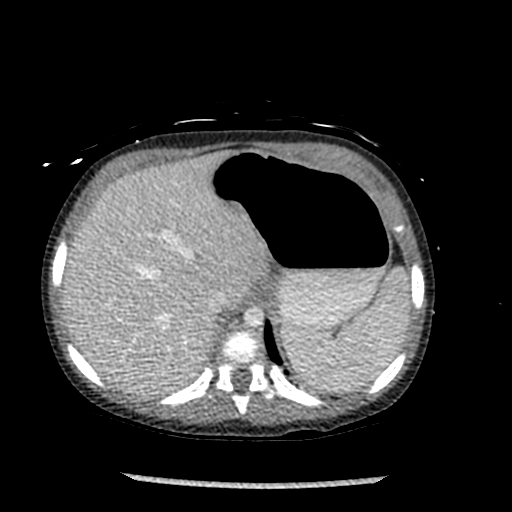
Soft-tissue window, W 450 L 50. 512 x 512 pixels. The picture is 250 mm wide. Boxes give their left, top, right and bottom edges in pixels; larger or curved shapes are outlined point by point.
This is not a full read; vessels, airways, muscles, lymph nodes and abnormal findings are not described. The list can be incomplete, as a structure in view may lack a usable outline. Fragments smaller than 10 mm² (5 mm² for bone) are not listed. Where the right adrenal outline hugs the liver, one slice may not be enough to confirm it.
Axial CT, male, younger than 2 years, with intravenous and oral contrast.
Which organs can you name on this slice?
Spinal canal, left lung, liver, spleen and stomach.
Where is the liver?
Outline (221, 150) (228, 153) (211, 168) (209, 189) (216, 200) (245, 218) (267, 256) (268, 271) (238, 303) (216, 312) (207, 356) (198, 374) (188, 384) (156, 398) (126, 395) (107, 382) (83, 357) (66, 330) (61, 296) (70, 245) (102, 192) (120, 176); 81.0 cm².
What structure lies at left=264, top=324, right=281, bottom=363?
Left lung.
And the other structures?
- Spinal canal: left=228, top=364, right=252, bottom=390
- Spleen: outline (396, 264) (403, 266) (407, 273) (410, 317) (405, 338) (395, 357) (357, 391) (336, 395) (320, 393) (309, 387) (288, 360) (280, 327) (295, 333) (318, 334) (342, 326) (372, 304) (386, 275); 20.3 cm²
- Stomach: outline (242, 150) (260, 150) (343, 172) (360, 182) (373, 197) (389, 228) (392, 253) (373, 297) (356, 315) (327, 330) (294, 331) (282, 325) (272, 306) (255, 297) (257, 284) (272, 270) (268, 251) (246, 216) (217, 198) (210, 187) (210, 175) (217, 163); 50.8 cm²
- Bones: left=52, top=242, right=66, bottom=285; outline (69, 345) (71, 345) (93, 369) (102, 385) (95, 383) (81, 372) (70, 357) (70, 353) (68, 350); outline (205, 368) (209, 368) (211, 370) (212, 375) (203, 395) (185, 401) (183, 403) (174, 405) (161, 403) (162, 400) (168, 396) (192, 384) (202, 374); left=216, top=364, right=232, bottom=391; left=224, top=332, right=256, bottom=361; left=232, top=395, right=249, bottom=413; left=249, top=364, right=268, bottom=391; outline (273, 366) (276, 366) (280, 370) (285, 379) (290, 384) (299, 390) (303, 390) (307, 394) (319, 400) (321, 403) (316, 405) (305, 405) (276, 393) (277, 390) (274, 386) (274, 381) (270, 375) (270, 371); outline (402, 354) (404, 356) (403, 362) (397, 373) (383, 387) (371, 393) (369, 391) (378, 376) (398, 356); left=411, top=265, right=423, bottom=307
- Skin surface: outline (236, 128) (302, 128) (345, 136) (383, 158) (404, 184) (429, 245) (434, 305) (425, 353) (417, 372) (401, 396) (383, 411) (326, 431) (277, 437) (183, 436) (146, 427) (101, 409) (73, 386) (60, 367) (43, 316) (42, 263) (58, 213) (83, 172) (102, 155) (146, 136) (175, 130)